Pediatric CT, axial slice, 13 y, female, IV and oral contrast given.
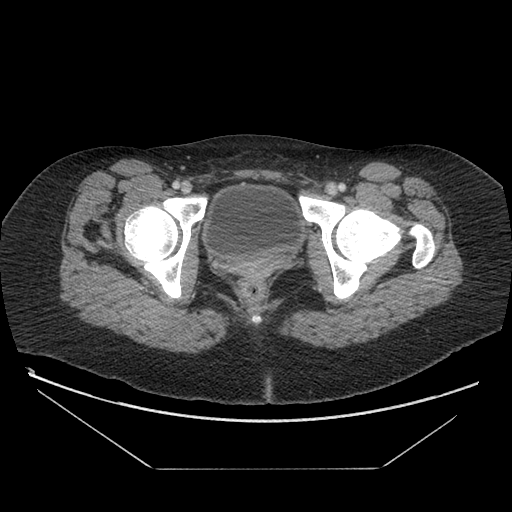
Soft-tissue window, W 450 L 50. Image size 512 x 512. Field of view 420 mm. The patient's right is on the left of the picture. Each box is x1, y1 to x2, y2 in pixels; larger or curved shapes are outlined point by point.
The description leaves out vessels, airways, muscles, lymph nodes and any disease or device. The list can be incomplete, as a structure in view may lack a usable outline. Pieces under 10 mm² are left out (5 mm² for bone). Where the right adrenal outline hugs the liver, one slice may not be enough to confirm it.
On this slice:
- Right femoral head: x1=124 y1=206 x2=177 y2=261; about 16.1 cm² on this slice
- Urinary bladder: outline [244, 183, 279, 188, 295, 201, 304, 225, 304, 236, 298, 251, 256, 259, 227, 260, 206, 250, 202, 228, 213, 197, 223, 188]; about 44.4 cm² on this slice
- Uterus and cervix: outline [282, 257, 290, 259, 288, 265, 286, 267, 276, 269, 267, 277, 262, 279, 225, 272, 217, 266, 217, 263, 219, 261, 247, 262]; about 6.8 cm² on this slice
- Rectum: x1=236 y1=279 x2=266 y2=312; about 5.4 cm² on this slice
- Left femoral head: x1=336 y1=210 x2=400 y2=262; x1=410 y1=224 x2=434 y2=268; about 21.6 cm² on this slice
- Other bones: outline [192, 197, 205, 198, 206, 205, 203, 217, 191, 225, 190, 239, 182, 260, 180, 274, 181, 293, 179, 297, 173, 298, 164, 291, 159, 281, 144, 268, 144, 264, 164, 258, 167, 259, 175, 255, 181, 245, 183, 234, 179, 224, 180, 222, 175, 217, 171, 217, 163, 209, 164, 201, 171, 198]; outline [300, 196, 333, 202, 345, 208, 345, 216, 335, 224, 331, 232, 332, 247, 345, 260, 348, 259, 356, 263, 363, 263, 366, 266, 366, 269, 359, 277, 357, 289, 345, 298, 339, 298, 333, 291, 333, 273, 321, 239, 322, 229, 316, 222, 308, 221, 304, 217, 299, 200]
- Outer skin contour: outline [231, 134, 282, 136, 352, 150, 424, 144, 453, 152, 481, 168, 499, 184, 510, 222, 510, 290, 498, 329, 404, 381, 347, 399, 310, 405, 294, 403, 247, 407, 170, 399, 144, 393, 121, 381, 53, 359, 23, 353, 14, 338, 2, 295, 0, 239, 2, 220, 29, 183, 55, 161, 90, 148, 153, 148]